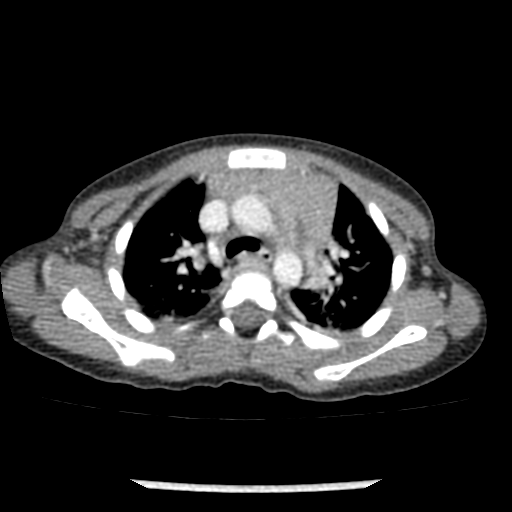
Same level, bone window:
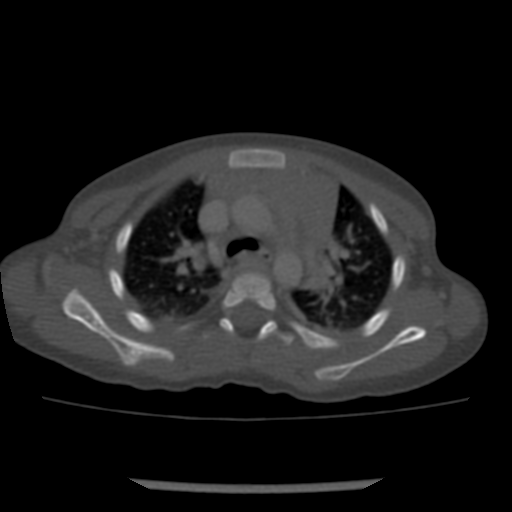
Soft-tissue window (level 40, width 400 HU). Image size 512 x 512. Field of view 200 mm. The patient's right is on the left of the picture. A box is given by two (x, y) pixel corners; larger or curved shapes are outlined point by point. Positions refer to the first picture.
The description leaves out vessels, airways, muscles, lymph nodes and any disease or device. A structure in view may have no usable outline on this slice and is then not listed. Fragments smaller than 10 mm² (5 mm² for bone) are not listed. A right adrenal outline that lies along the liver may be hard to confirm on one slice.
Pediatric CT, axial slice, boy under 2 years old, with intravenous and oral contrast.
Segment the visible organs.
- Spinal canal: (235, 304)-(261, 329)
- Right lung: outline (187, 176) (194, 177) (204, 190) (198, 220) (206, 238) (195, 251) (197, 261) (213, 263) (221, 280) (197, 312) (181, 317) (153, 317) (139, 307) (126, 289) (122, 275) (124, 254) (142, 214) (172, 185)
- Left lung: outline (342, 188) (347, 189) (359, 202) (391, 255) (389, 281) (383, 297) (367, 318) (354, 324) (335, 322) (322, 313) (310, 315) (293, 296) (297, 290) (307, 291) (325, 304) (342, 287) (344, 278) (341, 265) (351, 253) (333, 231)
- Thymus: outline (234, 171) (281, 171) (300, 176) (319, 175) (332, 180) (336, 187) (336, 198) (328, 235) (321, 241) (311, 240) (306, 235) (295, 206) (288, 199) (277, 196) (267, 185) (253, 183) (223, 195) (212, 195) (211, 178) (219, 173)
- Esophagus: (257, 248)-(272, 262)
- Bones: outline (74, 288) (98, 311) (111, 329) (134, 340) (166, 348) (174, 355) (174, 358) (171, 361) (159, 357) (142, 358) (134, 365) (126, 365) (114, 347) (104, 337) (66, 315) (62, 308) (62, 302); (108, 268)-(124, 299); (115, 222)-(132, 253); (125, 309)-(153, 332); (220, 317)-(233, 333); (223, 272)-(275, 310); (228, 148)-(285, 168); (257, 320)-(277, 340); (290, 322)-(338, 348); outline (409, 325) (416, 325) (424, 328) (426, 334) (419, 340) (392, 347) (380, 353) (371, 359) (353, 367) (343, 377) (339, 379) (319, 379) (315, 375) (314, 372) (320, 368) (352, 362) (372, 354) (385, 345) (402, 329); (362, 308)-(390, 336); (369, 203)-(388, 234); (392, 255)-(405, 290)
- Skin surface: outline (228, 133) (282, 134) (333, 144) (383, 165) (413, 187) (431, 214) (441, 258) (473, 286) (483, 303) (485, 329) (475, 351) (445, 375) (408, 391) (339, 402) (316, 402) (241, 385) (161, 390) (111, 383) (75, 371) (26, 347) (15, 335) (1, 307) (5, 303) (1, 259) (49, 233) (74, 198) (111, 170) (174, 144)